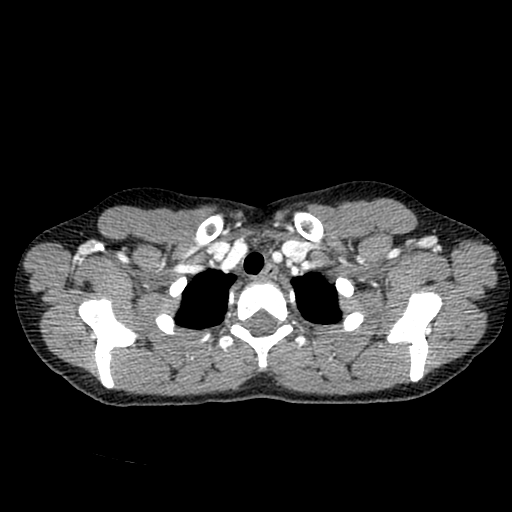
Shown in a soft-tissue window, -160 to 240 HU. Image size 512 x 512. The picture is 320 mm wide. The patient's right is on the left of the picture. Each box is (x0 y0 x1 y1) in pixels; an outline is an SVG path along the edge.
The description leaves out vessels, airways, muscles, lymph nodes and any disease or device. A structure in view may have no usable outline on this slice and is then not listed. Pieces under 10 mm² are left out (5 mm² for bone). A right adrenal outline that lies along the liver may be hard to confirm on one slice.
Axial CT image, boy aged 11, IV and oral contrast given.
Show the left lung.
At (292 273 339 323).
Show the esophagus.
At (260 263 278 278).
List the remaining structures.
- Spinal canal: (249 312 274 335)
- Right lung: (176 270 234 328)
- Bones: outline M101 299L109 300L115 319L135 335L130 345L114 346L110 350L111 358L109 367L113 381L111 387H107L102 383L94 355L97 340L92 336L93 329L82 319L79 313V307L84 302Z; (156 313 173 334); (169 277 186 296); (196 216 222 244); (220 336 232 348); outline M235 324L240 325L246 329L254 338L270 336L280 327L286 324H288L292 328V330L267 351L266 365L264 367H261L258 364V354L254 348L246 341L234 335L231 332V327Z; (237 283 287 320); (294 213 323 241); (335 277 353 297); (344 312 363 331); outline M422 292L436 294L441 299V305L437 313L428 323L429 332L424 334L428 345V352L423 373L420 378L413 381L409 375L411 365L409 353L412 343L408 339L391 343L387 337L394 324L403 315L412 294Z
- Skin surface: outline M360 180L394 186L432 210L475 229L496 248L510 272V297L493 340L463 370L425 395L381 403H293L248 399L194 405L115 406L86 395L52 370L24 333L14 298L16 271L24 251L44 231L82 214L112 194L130 188L154 187L259 205Z